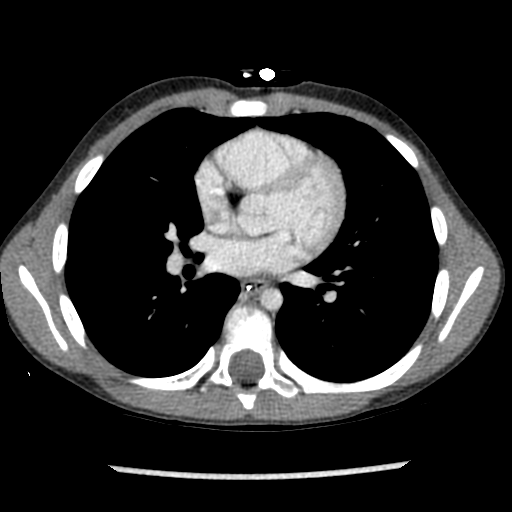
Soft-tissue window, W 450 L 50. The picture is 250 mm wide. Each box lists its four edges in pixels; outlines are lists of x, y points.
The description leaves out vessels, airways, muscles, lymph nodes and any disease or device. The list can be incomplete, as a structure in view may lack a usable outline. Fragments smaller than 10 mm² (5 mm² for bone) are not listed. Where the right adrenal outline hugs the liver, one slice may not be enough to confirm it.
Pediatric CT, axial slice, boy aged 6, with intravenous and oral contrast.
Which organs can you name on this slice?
Spinal canal, right lung, left lung, heart and esophagus.
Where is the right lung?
Outline (178, 108) (190, 108) (216, 118) (238, 118) (240, 131) (209, 149) (192, 173) (203, 226) (184, 240) (179, 237) (176, 224) (171, 220) (167, 223) (167, 228) (161, 233) (171, 244) (171, 250) (165, 257) (165, 272) (179, 279) (181, 294) (188, 290) (188, 283) (195, 283) (209, 274) (222, 274) (236, 280) (239, 292) (223, 316) (217, 338) (195, 364) (172, 375) (148, 377) (115, 365) (90, 338) (66, 284) (66, 265) (73, 257) (68, 252) (70, 221) (80, 195) (116, 148) (149, 122); left=183, top=265, right=194, bottom=278; 71.1 cm².
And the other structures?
- Spinal canal: left=228, top=351, right=263, bottom=384
- Left lung: outline (320, 112) (344, 116) (370, 127) (399, 153) (419, 179) (437, 244) (437, 270) (431, 304) (417, 336) (395, 362) (378, 373) (354, 381) (330, 381) (305, 371) (288, 356) (276, 334) (276, 319) (284, 303) (281, 289) (284, 283) (313, 291) (321, 284) (329, 284) (331, 287) (320, 296) (323, 302) (332, 304) (338, 297) (337, 289) (346, 282) (340, 275) (351, 270) (360, 271) (347, 263) (331, 271) (329, 275) (333, 278) (327, 281) (324, 273) (317, 275) (306, 269) (333, 243) (346, 218) (348, 188) (340, 164) (311, 141) (263, 127) (258, 122) (258, 118) with a hole (356, 239) (368, 242) (361, 242) (356, 248) (346, 245) with a hole (358, 307) (366, 311) (377, 326) (375, 329) (357, 310); 63.9 cm²
- Heart: outline (255, 127) (297, 138) (322, 152) (338, 165) (344, 184) (345, 210) (333, 239) (313, 259) (284, 274) (233, 273) (214, 259) (206, 243) (194, 176) (211, 151); 41.5 cm²
- Esophagus: left=241, top=278, right=262, bottom=301; 1.0 cm²
- Bones: outline (20, 266) (23, 266) (29, 272) (39, 292) (48, 305) (53, 324) (58, 333) (67, 344) (66, 349) (64, 350) (60, 347) (49, 328) (45, 314) (38, 301) (21, 282) (18, 269); left=52, top=225, right=67, bottom=271; outline (62, 296) (65, 296) (71, 302) (81, 322) (83, 328) (83, 345) (78, 343) (71, 334) (62, 315) (60, 308) (60, 298); outline (98, 156) (100, 156) (102, 159) (97, 170) (89, 182) (80, 191) (77, 191) (75, 189) (75, 182) (80, 170) (90, 160); outline (210, 348) (213, 348) (214, 350) (213, 364) (193, 385) (188, 388) (187, 387) (184, 389) (175, 390) (155, 389) (148, 388) (136, 381) (141, 379) (166, 378) (181, 374) (194, 367) (206, 355); outline (237, 310) (240, 312) (245, 310) (249, 317) (255, 312) (260, 312) (269, 320) (271, 332) (269, 342) (273, 354) (273, 368) (282, 377) (295, 385) (298, 390) (293, 396) (285, 397) (271, 387) (261, 388) (259, 386) (258, 383) (265, 373) (263, 359) (258, 352) (248, 347) (235, 351) (230, 356) (227, 367) (231, 379) (229, 385) (216, 383) (211, 379) (219, 367) (222, 350) (230, 341) (229, 338) (232, 333) (229, 325) (237, 323) (234, 320) (234, 315) (238, 314); left=231, top=100, right=265, bottom=115; left=238, top=393, right=255, bottom=409; outline (417, 347) (419, 347) (420, 350) (414, 362) (394, 382) (378, 389) (359, 392) (333, 390) (307, 393) (304, 391) (303, 387) (281, 369) (279, 365) (280, 353) (283, 352) (298, 369) (331, 388) (337, 389) (367, 380) (382, 373); left=387, top=135, right=417, bottom=166; left=431, top=208, right=447, bottom=243; left=432, top=270, right=448, bottom=316; outline (480, 266) (483, 268) (483, 271) (478, 284) (461, 307) (447, 335) (442, 340) (440, 340) (439, 334) (458, 302) (468, 278)
- Skin surface: outline (179, 76) (205, 76) (235, 87) (275, 89) (304, 82) (323, 83) (363, 93) (399, 116) (423, 141) (484, 227) (504, 266) (505, 286) (499, 306) (471, 352) (442, 377) (408, 399) (313, 427) (203, 427) (145, 417) (99, 399) (35, 359) (14, 333) (1, 302) (1, 237) (28, 209) (82, 137) (109, 108) (139, 88)